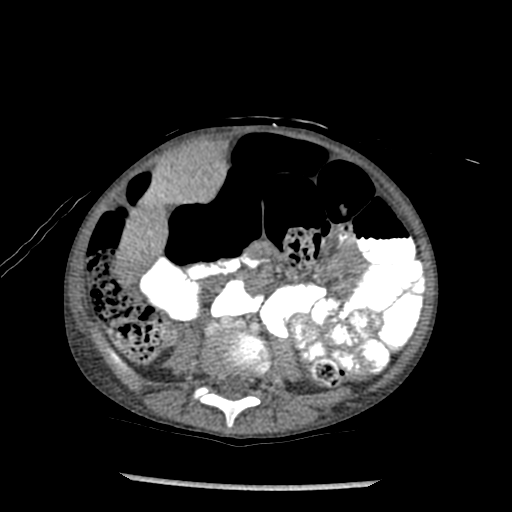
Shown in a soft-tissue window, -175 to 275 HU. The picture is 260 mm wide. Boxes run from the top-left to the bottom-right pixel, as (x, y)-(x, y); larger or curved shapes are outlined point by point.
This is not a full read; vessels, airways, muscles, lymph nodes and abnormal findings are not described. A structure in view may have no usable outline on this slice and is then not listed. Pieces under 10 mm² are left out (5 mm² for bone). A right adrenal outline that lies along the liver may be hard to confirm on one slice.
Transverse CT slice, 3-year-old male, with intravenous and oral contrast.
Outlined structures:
| Structure | Location |
|---|---|
| Liver | outline (231, 137) (235, 141) (229, 152) (227, 172) (215, 195) (205, 203) (177, 205) (167, 219) (163, 250) (133, 284) (123, 287) (112, 270) (114, 257) (129, 212) (148, 189) (156, 164) (169, 152) (190, 142) |
| Small intestine | outline (338, 226) (348, 226) (351, 235) (358, 240) (411, 238) (423, 267) (424, 300) (415, 328) (407, 343) (395, 351) (384, 368) (374, 375) (350, 377) (337, 360) (321, 354) (307, 363) (302, 374) (292, 378) (278, 368) (272, 341) (257, 312) (245, 316) (215, 317) (196, 329) (188, 319) (172, 317) (140, 285) (143, 276) (160, 258) (187, 269) (196, 264) (237, 259) (251, 244) (259, 241) (274, 246) (290, 273) (306, 274) (318, 264) |
| Large intestine | outline (142, 171) (150, 173) (149, 181) (143, 193) (127, 209) (111, 260) (111, 274) (120, 288) (143, 295) (166, 314) (173, 321) (174, 337) (164, 355) (139, 367) (117, 350) (92, 317) (85, 295) (84, 258) (99, 216) (120, 197) (126, 184); outline (253, 132) (274, 132) (304, 140) (359, 166) (393, 205) (408, 234) (379, 239) (360, 237) (353, 232) (350, 220) (337, 221) (330, 227) (317, 262) (302, 274) (285, 268) (278, 248) (265, 235) (253, 240) (235, 257) (189, 265) (173, 263) (165, 254) (173, 212) (180, 206) (212, 202) (226, 181) (237, 141); (309, 356)-(344, 387) |
| Bones | outline (201, 388) (206, 388) (209, 394) (213, 393) (226, 400) (237, 401) (248, 396) (253, 396) (259, 400) (259, 403) (242, 409) (233, 418) (233, 422) (229, 426) (226, 420) (226, 414) (223, 410) (217, 406) (204, 403) (200, 400) (198, 396) (195, 396) (196, 391); (233, 333)-(266, 362) |
| Skin surface | outline (224, 125) (257, 131) (298, 130) (345, 146) (383, 173) (401, 191) (417, 214) (431, 244) (437, 270) (438, 298) (433, 328) (423, 353) (407, 377) (390, 394) (365, 411) (334, 425) (284, 437) (235, 439) (157, 423) (127, 410) (97, 389) (83, 374) (70, 349) (64, 321) (65, 271) (76, 238) (97, 201) (144, 156) (167, 140) (193, 130) |